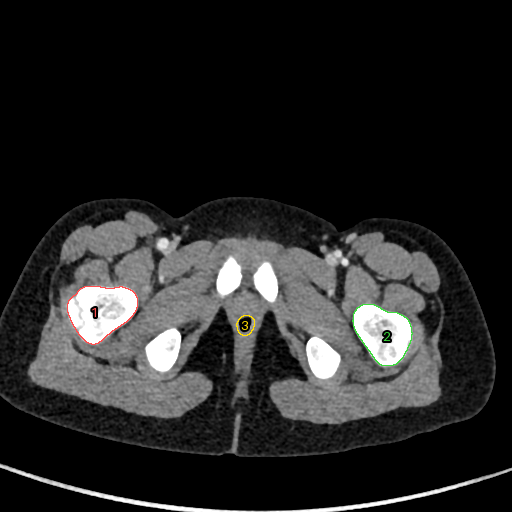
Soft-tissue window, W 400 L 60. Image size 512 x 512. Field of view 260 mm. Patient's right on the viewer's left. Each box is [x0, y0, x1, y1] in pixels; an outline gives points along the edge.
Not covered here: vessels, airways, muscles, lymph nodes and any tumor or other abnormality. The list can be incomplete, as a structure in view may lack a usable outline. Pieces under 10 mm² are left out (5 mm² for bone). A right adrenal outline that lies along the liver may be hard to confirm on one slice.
Transverse CT slice, female aged 6, with contrast.
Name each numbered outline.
1: right proximal femur
2: left proximal femur
3: rectum
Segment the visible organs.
Right proximal femur: outline 84,286 106,288 122,286 132,290 137,297 137,307 133,315 95,344 86,342 78,334 67,312 68,300. Rectum at [236, 315, 254, 335]. Left proximal femur: outline 362,304 374,304 388,312 397,312 408,319 412,332 411,340 403,357 396,364 379,364 356,333 352,321 353,313. Other bones: outline 171,328 174,328 180,335 180,346 178,354 175,361 169,369 165,371 160,371 155,369 148,361 145,348 158,335; outline 230,257 233,258 239,265 241,278 238,286 229,293 222,295 217,289 216,281 220,270; outline 264,262 267,262 271,266 277,281 277,294 273,301 267,300 256,288 254,283 254,274; outline 313,337 318,337 323,340 339,355 340,360 338,366 330,377 319,378 313,373 310,368 306,353 306,345 308,341. Outer skin contour at outline 226,197 280,201 341,226 370,218 401,219 419,224 440,237 455,254 471,282 493,345 494,381 481,409 458,423 395,443 321,458 254,460 191,457 107,443 52,427 1,401 1,304 38,242 61,216 86,202 107,198 139,199 180,213.